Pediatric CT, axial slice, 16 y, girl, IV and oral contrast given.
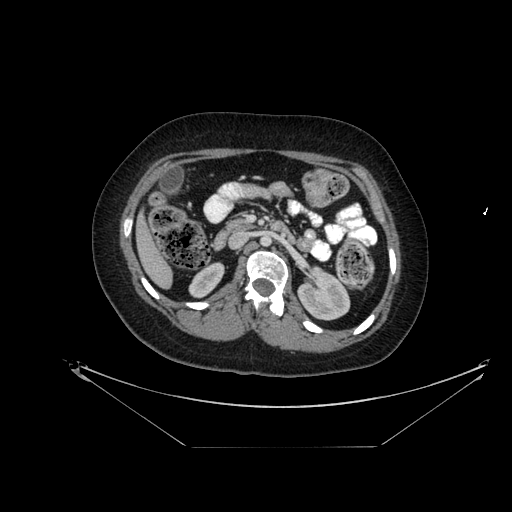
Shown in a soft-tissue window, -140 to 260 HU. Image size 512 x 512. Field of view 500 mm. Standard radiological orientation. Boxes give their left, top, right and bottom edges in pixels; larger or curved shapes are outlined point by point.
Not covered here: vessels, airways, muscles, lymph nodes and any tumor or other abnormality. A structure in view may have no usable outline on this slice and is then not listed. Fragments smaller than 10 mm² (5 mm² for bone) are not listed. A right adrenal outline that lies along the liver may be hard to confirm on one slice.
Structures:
Vertebral canal: outline (257, 279) (264, 279) (270, 282) (274, 287) (273, 291) (268, 295) (263, 295) (259, 293) (254, 286) (254, 282)
Liver: outline (142, 209) (143, 217) (153, 243) (172, 273) (171, 285) (166, 289) (156, 284) (148, 276) (138, 256) (136, 247) (136, 221)
Gallbladder: outline (173, 166) (178, 166) (183, 170) (183, 181) (177, 191) (169, 195) (162, 191) (160, 188) (160, 177) (167, 169)
Duodenum: outline (239, 217) (251, 224) (253, 227) (247, 230) (233, 231) (228, 235) (224, 246) (218, 250) (215, 250) (213, 243) (219, 231); outline (277, 220) (282, 221) (287, 226) (294, 237) (295, 242) (293, 244) (289, 242) (285, 233) (275, 231) (270, 227) (271, 224)
Small bowel: outline (234, 181) (252, 183) (266, 188) (272, 182) (283, 181) (293, 193) (290, 198) (319, 214) (323, 220) (322, 223) (318, 227) (313, 227) (309, 217) (303, 212) (291, 216) (287, 211) (287, 201) (289, 198) (278, 195) (274, 195) (271, 201) (260, 196) (251, 199) (239, 199) (232, 204) (230, 211) (223, 219) (217, 223) (210, 222) (203, 212) (204, 202) (222, 184); outline (356, 202) (361, 206) (362, 216) (366, 219) (366, 224) (372, 227) (376, 233) (376, 242) (373, 245) (367, 246) (357, 238) (346, 239) (344, 235) (337, 243) (331, 243) (329, 245) (331, 254) (325, 261) (318, 259) (307, 251) (301, 251) (297, 247) (297, 239) (302, 236) (307, 229) (313, 230) (317, 239) (319, 238) (326, 242) (324, 226) (335, 220) (335, 214) (338, 211)
Large bowel: outline (155, 191) (162, 193) (168, 204) (183, 210) (190, 220) (200, 224) (211, 254) (203, 267) (192, 270) (178, 268) (161, 253) (148, 223) (148, 214) (153, 208) (148, 202) (148, 198); outline (315, 168) (325, 168) (344, 175) (349, 181) (348, 191) (341, 198) (324, 207) (312, 206) (306, 199) (306, 191) (302, 185) (301, 180) (304, 173); outline (351, 240) (361, 243) (367, 249) (374, 264) (373, 274) (361, 290) (353, 289) (342, 282) (338, 277) (335, 268) (336, 257) (340, 246)
Right kidney: outline (216, 262) (220, 262) (224, 267) (223, 274) (219, 281) (208, 293) (202, 297) (192, 296) (189, 291) (189, 286) (195, 275) (207, 266)
Left kidney: outline (315, 267) (319, 267) (323, 271) (334, 276) (347, 292) (349, 308) (341, 316) (327, 320) (319, 319) (313, 316) (302, 304) (297, 290) (310, 277) (311, 271)
Bone: left=124, top=220, right=131, bottom=235; outline (142, 278) (144, 278) (157, 293) (159, 296) (157, 298) (153, 296) (145, 288) (142, 282); outline (189, 302) (205, 302) (207, 305) (202, 309) (195, 309) (187, 305); outline (256, 252) (274, 253) (283, 260) (287, 268) (287, 278) (282, 292) (283, 310) (280, 315) (277, 315) (270, 309) (272, 302) (269, 298) (267, 301) (260, 301) (257, 306) (254, 304) (252, 299) (245, 298) (248, 292) (246, 287) (250, 282) (247, 271) (247, 262) (250, 256) with a hole (258, 277) (269, 279) (275, 286) (275, 291) (268, 299) (261, 296) (252, 287) (251, 283); outline (305, 321) (309, 321) (316, 325) (321, 331) (310, 331) (304, 325) (303, 323); outline (371, 315) (374, 317) (372, 322) (364, 330) (355, 334) (354, 330); outline (391, 249) (395, 256) (395, 271) (393, 273) (390, 269) (389, 251)
Body surface (skin): outline (198, 112) (306, 114) (334, 118) (367, 132) (387, 151) (423, 219) (429, 259) (427, 284) (419, 313) (390, 355) (368, 367) (327, 375) (242, 375) (200, 369) (167, 359) (137, 339) (123, 323) (102, 290) (94, 268) (92, 219) (98, 198) (120, 163) (152, 131) (170, 120)